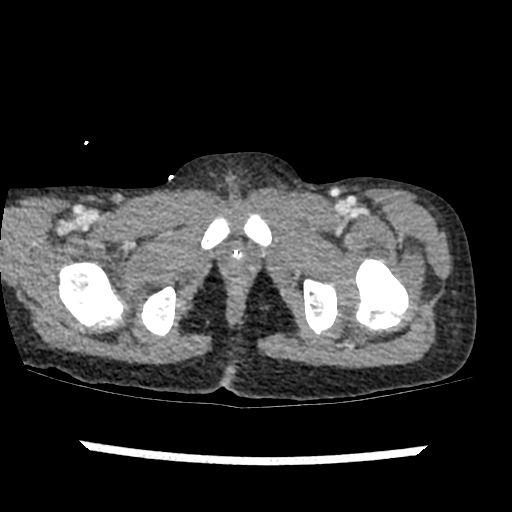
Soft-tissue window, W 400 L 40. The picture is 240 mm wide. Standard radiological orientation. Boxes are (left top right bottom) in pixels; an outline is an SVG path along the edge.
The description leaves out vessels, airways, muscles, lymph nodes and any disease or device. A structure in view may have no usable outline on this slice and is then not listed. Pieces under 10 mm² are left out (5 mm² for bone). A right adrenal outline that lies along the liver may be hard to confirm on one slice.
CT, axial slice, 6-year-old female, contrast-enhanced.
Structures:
Upper right femur: outline M76 263L94 264L103 271L113 295L123 306L119 314L121 320L117 324L101 328L89 327L83 324L65 305L59 294L60 271L66 266Z
Rectum: (228 275 249 295)
Upper left femur: outline M368 259L377 260L384 264L407 294L408 303L405 312L401 319L391 327L370 329L356 317L361 304L356 274L360 265Z
Remaining bones: (141 286 176 335); (201 218 229 249); (244 215 271 246); (303 279 337 333)
Body surface (skin): outline M233 152L269 154L315 182L354 177L384 178L418 186L444 200L464 230L475 289V333L471 349L460 368L439 382L421 387L296 401L249 399L221 392L205 395L160 393L94 384L29 363L16 343L1 302V208L7 199L17 190L30 187L90 185L152 189L164 185L192 160Z